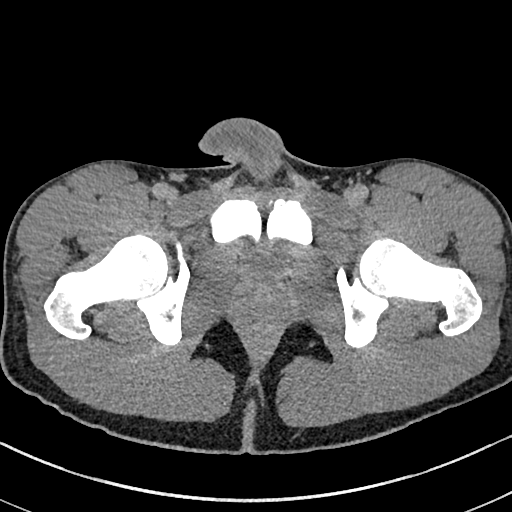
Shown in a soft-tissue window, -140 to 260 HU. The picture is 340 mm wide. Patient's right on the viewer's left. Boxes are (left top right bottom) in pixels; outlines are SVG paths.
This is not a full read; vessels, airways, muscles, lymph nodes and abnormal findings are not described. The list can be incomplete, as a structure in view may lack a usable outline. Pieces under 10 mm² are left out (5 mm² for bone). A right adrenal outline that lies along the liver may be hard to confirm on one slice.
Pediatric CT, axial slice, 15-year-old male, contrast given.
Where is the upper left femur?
Outline M384 239L399 242L433 265L463 272L471 281L481 303L477 319L464 331L447 335L439 327L448 318L446 307L441 301L380 295L371 291L360 274L361 260L371 244Z.
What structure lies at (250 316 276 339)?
Rectum.
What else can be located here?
- Upper right femur: outline M132 236L149 238L163 251L167 272L162 285L151 295L142 298L121 297L89 303L81 313V321L90 327V333L83 338L62 334L47 318L44 306L57 282L68 273H80L93 267L119 242Z
- Bladder: (238 237 295 278)
- Remaining bones: outline M178 243L181 246L182 257L189 271V279L181 310V337L176 344L167 346L158 341L151 332L147 318L137 306V302L154 294L169 277L174 282L177 279L180 267L176 246Z; (210 199 261 243); (267 199 312 246); outline M340 268L344 271L347 283L350 286L353 284L354 279L357 278L364 288L377 295L384 296L388 302V306L377 319L375 335L368 343L359 348L348 344L344 337V309L336 280Z
- Body surface (skin): outline M229 118H248L266 125L277 133L291 152L315 164L359 166L382 160L415 158L460 172L486 187L510 213L511 219V382L378 439L290 455H211L126 441L66 417L11 383L0 368L1 251L22 203L49 180L91 162L125 160L164 168L202 166L209 161L201 146L203 136L212 126Z